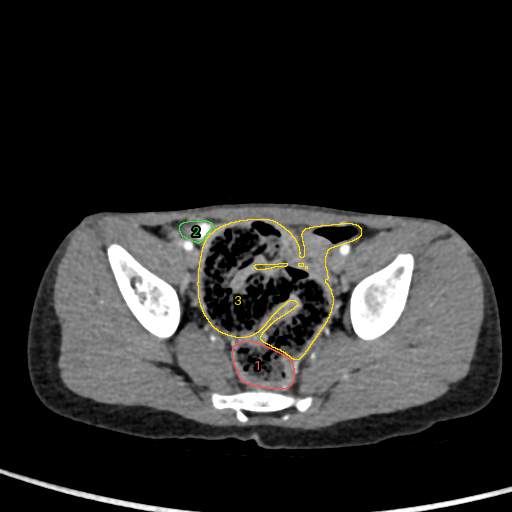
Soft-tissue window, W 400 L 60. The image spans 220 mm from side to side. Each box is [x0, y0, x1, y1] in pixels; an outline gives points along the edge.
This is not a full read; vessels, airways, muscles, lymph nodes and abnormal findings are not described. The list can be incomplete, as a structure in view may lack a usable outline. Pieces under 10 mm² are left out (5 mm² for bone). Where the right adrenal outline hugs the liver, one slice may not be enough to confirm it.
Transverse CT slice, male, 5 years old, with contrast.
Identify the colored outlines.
1: rectum
2: small intestine
3: large intestine
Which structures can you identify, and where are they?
- Small intestine: [179, 220, 213, 243]; 1.1 cm²
- Large intestine: outline 247,219 269,219 283,226 295,238 301,257 304,255 301,234 305,228 340,223 352,223 361,228 358,238 327,251 325,266 328,278 325,281 333,296 331,312 299,359 291,358 260,339 262,332 274,320 297,304 294,300 282,306 258,332 246,337 218,331 200,306 198,268 206,238 220,226; 27.7 cm²
- Rectum: [232, 341, 294, 389]; 4.3 cm²
- Bones: outline 114,244 123,248 142,267 163,280 175,291 179,304 179,320 175,330 169,336 159,337 153,334 143,326 126,303 108,256 108,249; outline 247,392 265,392 279,394 292,398 294,401 286,407 269,411 257,411 240,408 239,411 246,418 245,421 241,421 237,417 237,411 235,409 230,407 217,408 215,407 212,400 212,396 214,394 218,394 221,396 232,396; [282, 415, 289, 421]; [296, 398, 311, 411]; outline 400,254 410,254 413,259 404,307 399,317 385,332 373,339 363,339 354,330 351,321 352,293 361,281 389,265
- Skin surface: outline 228,203 301,203 341,211 413,216 435,220 454,230 483,263 497,301 502,368 490,400 469,415 409,436 359,447 306,450 269,449 240,441 135,437 74,421 46,406 30,379 27,337 38,286 64,237 82,220 101,212 174,210